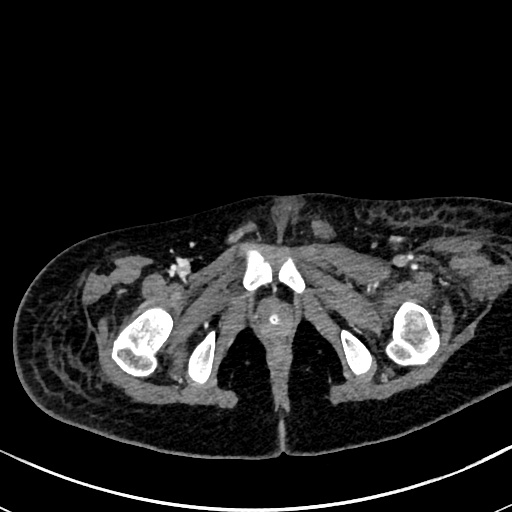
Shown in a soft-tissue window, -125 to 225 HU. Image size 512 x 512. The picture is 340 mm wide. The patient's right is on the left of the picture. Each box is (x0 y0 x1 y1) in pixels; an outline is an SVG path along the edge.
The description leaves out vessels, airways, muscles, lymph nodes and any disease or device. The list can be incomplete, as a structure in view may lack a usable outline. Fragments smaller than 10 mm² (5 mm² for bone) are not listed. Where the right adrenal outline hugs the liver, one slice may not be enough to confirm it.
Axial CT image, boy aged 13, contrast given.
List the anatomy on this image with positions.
The right proximal femur is at outline M153 308L164 310L171 316L172 328L167 338L153 354L156 361L154 370L143 376L133 375L124 370L112 357L114 343L132 322L144 312Z. Gonads (testes): (243 223 256 231); (312 221 329 236). Urinary bladder at outline M266 297L280 298L289 306L293 315L294 322L290 333L279 339H270L264 336L260 333L256 326V310L260 302Z. Left proximal femur: outline M407 302L421 306L427 311L439 339L434 353L426 362L421 364H399L386 352L387 346L394 339L392 335L394 331V318L402 305Z. Other bones at outline M212 332L215 336V344L213 350L211 370L206 380L201 383L190 376L188 372V365L195 349Z; outline M252 251L257 252L263 260L269 265L271 269V279L260 284L254 289H248L244 285V277L248 268L249 255Z; outline M288 260H290L293 263L295 269L303 281L304 288L301 291H296L279 278L280 270Z; outline M343 331L348 332L356 338L368 351L371 357V362L366 371L362 373H356L348 364L342 344L341 336Z. Outer skin contour: outline M311 192L377 200L472 196L510 202V389L391 441L312 457L282 456L239 461L167 455L107 439L55 420L27 394L14 363V320L32 281L62 251L104 232L170 220L245 198Z.